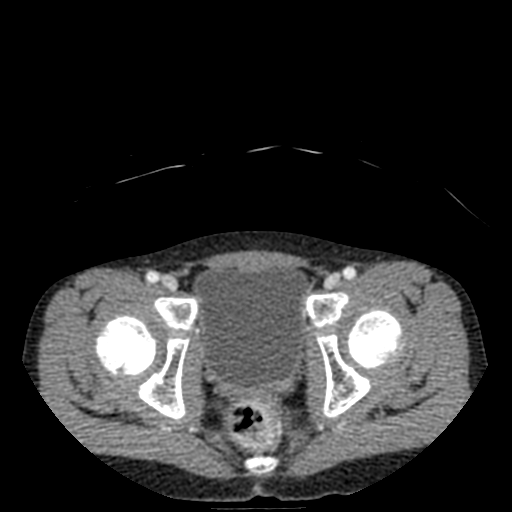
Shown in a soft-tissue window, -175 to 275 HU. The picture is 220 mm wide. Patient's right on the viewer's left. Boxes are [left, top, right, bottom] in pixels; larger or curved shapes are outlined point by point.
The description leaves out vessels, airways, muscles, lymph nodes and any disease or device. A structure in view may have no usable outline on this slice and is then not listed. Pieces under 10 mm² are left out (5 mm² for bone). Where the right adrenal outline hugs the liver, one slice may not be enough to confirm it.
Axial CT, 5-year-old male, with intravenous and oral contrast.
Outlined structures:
Right femoral head: outline 120,317 132,317 138,320 151,334 155,342 152,361 145,369 135,375 117,374 109,371 101,363 96,353 98,334 107,323
Urinary bladder: outline 283,270 300,272 305,279 302,352 294,374 271,393 246,391 223,383 210,371 205,360 196,293 198,277 209,271
Rectum: outline 239,399 262,402 271,406 278,414 281,420 281,436 279,445 274,452 268,454 248,453 236,447 229,438 224,427 224,414 227,408
Left femoral head: outline 377,310 387,312 399,323 401,335 395,349 383,364 374,368 366,368 357,363 352,357 348,346 348,335 359,317
Other bones: outline 171,338 188,339 181,375 181,394 185,412 177,419 161,413 144,401 138,393 139,387 144,382 154,373 161,371 167,358 167,343; outline 159,298 193,298 196,301 197,311 188,329 183,329 180,327 176,329 167,324 154,305 155,301; [246, 457, 276, 474]; outline 333,293 345,294 348,298 347,302 341,308 340,316 335,321 330,324 326,323 318,327 314,323 315,321 309,315 306,309 306,301 308,297 311,295; outline 332,334 337,338 337,349 343,362 353,368 359,375 366,378 369,381 370,387 364,395 347,409 335,416 329,417 324,413 323,409 327,380 323,354 317,338
Skin surface: outline 244,230 292,232 406,256 446,273 467,294 483,341 484,363 480,376 447,425 393,471 356,490 304,501 234,506 181,499 152,489 109,465 64,425 42,396 26,365 24,344 34,309 52,285 97,264 152,252 201,236